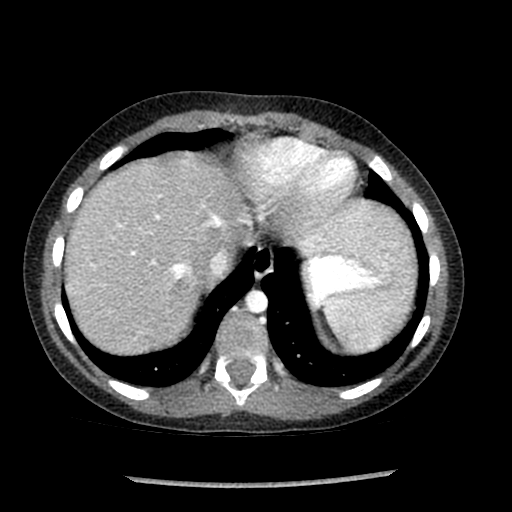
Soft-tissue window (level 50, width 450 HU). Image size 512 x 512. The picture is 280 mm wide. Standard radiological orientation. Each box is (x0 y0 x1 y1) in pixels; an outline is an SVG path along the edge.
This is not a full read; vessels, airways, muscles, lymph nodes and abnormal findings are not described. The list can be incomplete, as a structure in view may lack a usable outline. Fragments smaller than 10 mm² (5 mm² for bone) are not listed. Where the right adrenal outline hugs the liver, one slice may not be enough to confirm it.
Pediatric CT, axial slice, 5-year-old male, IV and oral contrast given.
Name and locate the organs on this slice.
- Liver: outline M182 152L214 158L231 177L245 206V239L235 253L229 272L195 305L185 331L174 345L140 354L110 353L95 345L81 331L68 301L65 260L72 223L88 194L112 173L138 160Z
- Right lung: outline M250 251L253 253L251 286L223 314L213 340L199 363L178 381L167 385H146L116 377L97 365L78 342L74 329L100 352L120 358L145 356L174 348L193 331L208 297Z; outline M214 128L222 130L226 133V135L198 149H167L153 155L136 157L133 159L126 158L141 144L160 134L166 132L192 134Z
- Spinal canal: (227 359 253 384)
- Heart: outline M264 136H290L349 153L357 164L358 174L348 198L330 215L308 227L291 233L274 230L256 209L235 168L238 149L247 141Z
- Esophagus: (252 246 272 277)
- Left lung: outline M371 173L381 179L410 213L419 229L427 255V290L423 310L403 350L380 371L343 385L310 383L286 366L274 348L268 330L270 301L262 288V280L274 272L278 251L284 252L283 262L295 271L317 343L332 356L359 358L381 350L402 333L418 308L422 293L420 258L414 234L395 207L367 195Z
- Stomach: outline M317 254H337L351 258L370 268L383 280L372 288L332 295L321 304L316 305L312 299L308 284L307 263L312 256Z
- Spleen: outline M390 287L397 288L402 297L399 313L390 330L381 339L369 345L343 347L326 318L325 303L336 296L372 292Z
- Bones: (52 237 64 265); (55 304 72 340); (67 188 83 211); (100 147 123 169); outline M111 381H117L141 389L147 394V397L144 399L137 400L129 398L116 391L110 384Z; outline M257 355H261L265 361L266 379L260 383L253 391L250 392L244 400V402L241 405H239L236 402L235 397L221 382H219L216 379V365L221 358H223L225 362L230 360L224 366L230 378L227 383L231 388L237 391H241L250 388L254 385L250 381L256 368V364L252 361V359L254 356Z; outline M375 379H378L380 381L379 383L368 392L350 399L341 396L342 392L351 390Z; (369 156 391 180); (412 316 430 346); (413 203 428 232); (430 254 440 284)
- Skin surface: outline M192 90L296 95L337 104L375 126L427 180L445 210L459 244L463 263V298L455 329L444 352L424 380L404 398L371 417L328 431L198 435L140 425L112 415L80 394L55 369L36 334L24 291V250L34 214L67 160L110 117L152 96Z